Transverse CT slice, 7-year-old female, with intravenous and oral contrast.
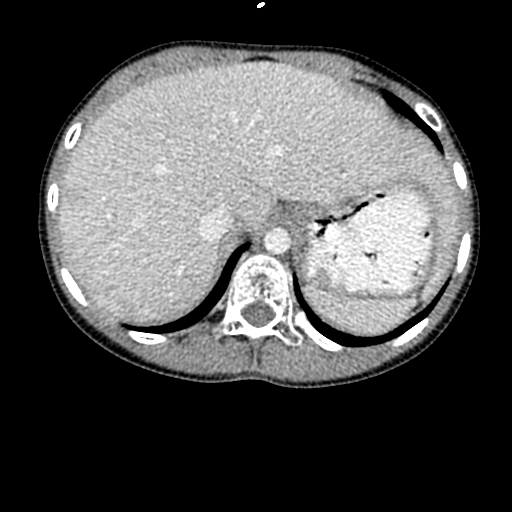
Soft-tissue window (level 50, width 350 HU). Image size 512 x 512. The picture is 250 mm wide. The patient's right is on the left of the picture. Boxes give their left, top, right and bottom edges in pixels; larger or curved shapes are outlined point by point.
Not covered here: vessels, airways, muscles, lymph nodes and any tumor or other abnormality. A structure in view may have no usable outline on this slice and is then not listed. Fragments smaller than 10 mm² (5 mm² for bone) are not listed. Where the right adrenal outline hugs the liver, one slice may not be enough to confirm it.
Outlined structures:
| Label | Position |
|---|---|
| Spinal canal | left=244, top=302, right=272, bottom=326 |
| Right lung | outline (242, 246) (244, 246) (245, 249) (241, 253) (231, 273) (225, 291) (201, 320) (188, 327) (172, 332) (155, 333) (147, 330) (147, 328) (152, 326) (158, 326) (172, 322) (195, 308) (205, 298) (218, 280) (228, 258) (236, 249); about 3.5 cm² on this slice |
| Left lung | outline (300, 300) (302, 300) (322, 322) (333, 329) (345, 334) (363, 338) (374, 338) (388, 334) (419, 313) (426, 309) (428, 309) (428, 311) (422, 319) (395, 337) (369, 345) (350, 346) (338, 343) (321, 333) (310, 321); outline (388, 94) (391, 94) (404, 102) (433, 131) (436, 139) (434, 140) (420, 127) (394, 108) (386, 99) (386, 95); about 4.2 cm² on this slice |
| Liver | outline (244, 62) (284, 64) (355, 84) (394, 108) (434, 144) (453, 182) (458, 230) (449, 264) (431, 291) (427, 287) (440, 250) (434, 199) (421, 177) (400, 174) (369, 183) (330, 205) (289, 204) (270, 209) (231, 247) (201, 300) (171, 320) (156, 324) (121, 321) (84, 292) (66, 264) (59, 235) (66, 172) (83, 135) (108, 107) (145, 84) (177, 74); about 145.3 cm² on this slice |
| Spleen | outline (305, 284) (328, 292) (356, 297) (413, 295) (417, 298) (410, 311) (392, 328) (377, 334) (362, 335) (339, 329) (323, 319) (309, 301) (304, 289); about 8.2 cm² on this slice |
| Stomach | outline (398, 181) (419, 185) (429, 200) (433, 248) (423, 278) (414, 287) (397, 292) (346, 290) (308, 280) (301, 266) (307, 213) (343, 206) (380, 185); about 28.4 cm² on this slice |
| Skeleton | left=47, top=184, right=58, bottom=210; left=61, top=268, right=86, bottom=304; left=65, top=123, right=80, bottom=148; left=130, top=331, right=164, bottom=344; outline (258, 255) (273, 258) (287, 274) (291, 324) (301, 336) (299, 343) (284, 343) (275, 334) (255, 337) (244, 333) (226, 334) (222, 337) (216, 334) (217, 324) (225, 317) (238, 270) (250, 258) with a hole (256, 297) (263, 298) (276, 312) (276, 316) (260, 328) (250, 325) (239, 312) (244, 304); outline (301, 312) (303, 313) (307, 322) (317, 332) (340, 347) (337, 350) (327, 350) (310, 337) (306, 331) (295, 322) (296, 316); outline (425, 319) (427, 320) (427, 323) (415, 336) (402, 344) (394, 344) (394, 342) (399, 337); left=416, top=103, right=443, bottom=130; left=453, top=162, right=466, bottom=188; left=457, top=234, right=470, bottom=271 |
| Outer skin contour | outline (177, 40) (317, 45) (350, 50) (406, 78) (441, 109) (473, 172) (479, 201) (479, 253) (471, 283) (456, 313) (422, 352) (379, 375) (329, 387) (293, 388) (262, 381) (197, 382) (161, 375) (117, 357) (83, 333) (66, 314) (50, 284) (38, 233) (40, 181) (52, 143) (73, 108) (110, 70) (142, 50) |